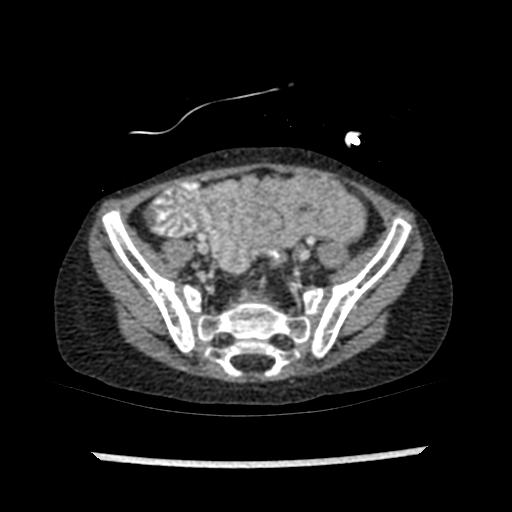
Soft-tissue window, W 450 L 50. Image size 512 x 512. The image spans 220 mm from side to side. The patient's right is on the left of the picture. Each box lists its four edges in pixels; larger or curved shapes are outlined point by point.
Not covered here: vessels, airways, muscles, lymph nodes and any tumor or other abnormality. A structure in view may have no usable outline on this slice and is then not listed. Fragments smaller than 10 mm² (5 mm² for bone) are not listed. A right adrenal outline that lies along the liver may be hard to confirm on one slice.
Transverse CT slice, boy aged 2, IV contrast given.
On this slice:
Small intestine: outline (249, 173) (256, 173) (258, 179) (269, 173) (278, 178) (308, 174) (339, 180) (368, 210) (362, 236) (351, 245) (312, 234) (304, 235) (292, 247) (255, 242) (247, 249) (248, 270) (236, 275) (220, 267) (212, 254) (206, 231) (195, 231) (184, 238) (161, 238) (145, 227) (144, 211) (166, 188) (181, 182) (199, 182) (203, 188) (228, 178) (237, 181). Large intestine at left=249, top=244, right=289, bottom=271. Skeleton at outline (112, 211) (119, 213) (127, 235) (148, 265) (158, 275) (174, 283) (174, 292) (189, 318) (193, 336) (193, 346) (188, 351) (179, 348) (170, 334) (157, 304) (117, 254) (102, 220) (107, 213); left=183, top=285, right=200, bottom=312; outline (250, 303) (264, 304) (286, 317) (306, 318) (309, 322) (307, 339) (295, 343) (282, 332) (275, 332) (265, 339) (256, 337) (238, 338) (230, 331) (218, 331) (208, 341) (199, 337) (198, 322) (202, 313) (213, 311) (223, 314) (234, 310) (241, 304); outline (243, 341) (265, 343) (282, 352) (289, 352) (294, 348) (297, 348) (301, 352) (301, 357) (295, 361) (290, 361) (283, 365) (276, 374) (266, 375) (266, 372) (269, 371) (275, 364) (275, 357) (266, 353) (260, 347) (242, 347) (239, 353) (234, 354) (229, 358) (229, 363) (231, 366) (240, 373) (239, 375) (231, 375) (216, 361) (215, 358) (208, 358) (204, 355) (203, 349) (207, 345) (215, 348) (222, 347) (224, 349) (228, 349) (238, 342); left=304, top=288, right=322, bottom=313; outline (397, 218) (402, 219) (410, 226) (401, 249) (389, 267) (355, 301) (330, 347) (323, 355) (317, 356) (312, 350) (314, 334) (324, 309) (332, 297) (332, 289) (336, 285) (353, 279) (366, 266) (382, 246). Outer skin contour: outline (248, 146) (297, 147) (339, 158) (399, 194) (422, 215) (443, 253) (452, 286) (449, 325) (433, 356) (415, 372) (380, 387) (274, 407) (184, 403) (117, 389) (73, 369) (58, 348) (54, 293) (64, 256) (90, 209) (108, 194) (191, 158).